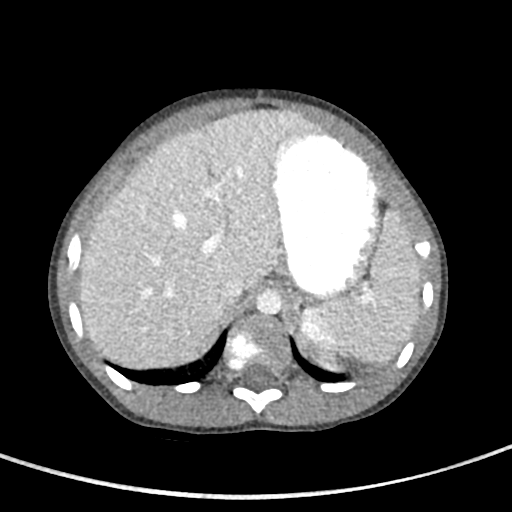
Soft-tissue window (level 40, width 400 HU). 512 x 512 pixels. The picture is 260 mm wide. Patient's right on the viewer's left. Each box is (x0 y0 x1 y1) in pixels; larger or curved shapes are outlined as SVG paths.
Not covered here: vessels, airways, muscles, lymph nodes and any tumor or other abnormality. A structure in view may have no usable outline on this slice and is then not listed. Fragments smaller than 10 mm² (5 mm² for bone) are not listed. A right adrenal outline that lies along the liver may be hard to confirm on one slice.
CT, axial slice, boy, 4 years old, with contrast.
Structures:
[{"structure": "liver", "location": ["outline M254 110L298 112L325 126V129L291 133L275 147L271 184L281 245L280 260L249 291L236 299L218 335L196 358L147 368L114 363L90 341L79 302L84 253L98 214L121 182L164 141L202 122Z"]},
{"structure": "right lung", "location": ["(167 379 184 382)"]},
{"structure": "spinal canal", "location": ["(240 361 274 390)"]},
{"structure": "stomach", "location": ["outline M305 131L326 132L356 150L369 164L383 199L379 235L363 277L353 287L327 299L301 293L286 273L273 187V165L278 145L285 138Z"]},
{"structure": "left adrenal gland", "location": ["(288 288 307 315)"]},
{"structure": "left kidney", "location": ["(296 306 344 370)"]},
{"structure": "spleen", "location": ["outline M389 208L403 217L421 264L420 311L415 327L396 354L378 363H367L339 353L334 329L321 304L347 292H364L370 287V266L384 214Z"]},
{"structure": "bones", "location": ["(68 237 80 267)", "(70 304 81 334)", "(107 368 130 389)", "(177 382 198 392)", "outline M238 335L243 336L247 342L254 345L258 350L249 356L240 367L235 368L230 364L231 360L234 357L230 342Z", "outline M237 388H245L257 394L265 390L275 389L280 392V395L276 399L268 402L261 410L257 411L245 400L237 397L234 394V391Z", "(322 382 352 391)", "(398 344 413 366)", "(416 242 429 256)", "(424 283 432 305)"]},
{"structure": "skin surface", "location": ["outline M227 87L301 92L351 114L384 144L437 227L447 262V307L441 333L429 357L403 392L367 417L326 430L302 433L254 431L196 435L145 427L122 416L94 390L71 361L57 335L48 303V268L56 233L74 197L121 140L148 116L185 96Z"]}]